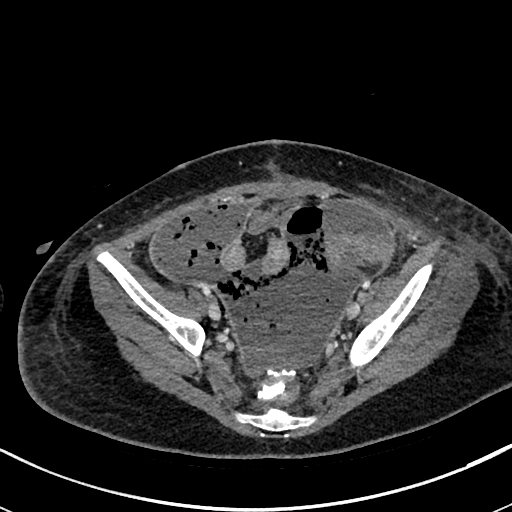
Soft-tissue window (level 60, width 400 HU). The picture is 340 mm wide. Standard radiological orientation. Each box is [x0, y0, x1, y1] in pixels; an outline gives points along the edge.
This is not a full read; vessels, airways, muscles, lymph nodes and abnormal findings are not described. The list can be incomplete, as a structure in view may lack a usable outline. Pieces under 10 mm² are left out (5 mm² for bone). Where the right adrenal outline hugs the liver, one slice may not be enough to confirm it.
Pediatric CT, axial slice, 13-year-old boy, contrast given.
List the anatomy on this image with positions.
Small intestine: [224, 245, 245, 269]; [262, 238, 286, 274]. Rectum at [255, 375, 300, 406]. Bones at outline 106,251 159,304 173,314 192,319 201,326 205,336 201,350 197,355 195,356 188,351 165,327 132,299 114,275 98,260 98,256; outline 270,409 280,410 285,412 289,416 295,418 314,418 314,420 308,425 301,425 292,429 276,430 265,429 254,425 249,421 242,422 237,417 238,414 249,416 262,416 266,414; outline 425,265 430,265 431,270 424,288 412,308 381,349 369,361 361,365 354,365 350,358 350,352 356,338 366,326 379,317 393,303 417,271. Skin surface at outline 269,139 328,146 396,168 456,194 511,231 511,388 426,429 339,455 295,461 276,458 251,461 203,459 144,449 80,429 42,409 22,380 17,334 24,298 47,252 99,212 179,164 223,148.